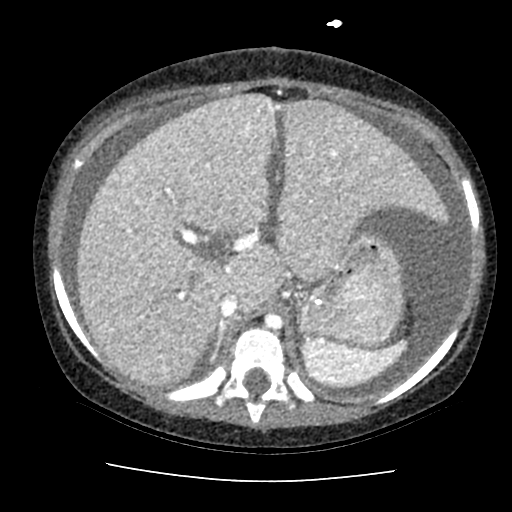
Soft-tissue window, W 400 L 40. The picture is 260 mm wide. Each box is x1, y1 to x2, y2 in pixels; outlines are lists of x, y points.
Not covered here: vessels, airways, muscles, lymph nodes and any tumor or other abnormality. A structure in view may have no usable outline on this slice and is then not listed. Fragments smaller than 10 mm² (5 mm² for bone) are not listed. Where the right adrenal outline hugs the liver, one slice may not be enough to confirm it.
CT, axial slice, boy aged 4, contrast-enhanced.
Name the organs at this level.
Liver, right adrenal gland, spinal canal, stomach and spleen.
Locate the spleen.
Outline [305, 337, 365, 349, 389, 346, 402, 338, 407, 340, 408, 345, 397, 361, 375, 379, 353, 387, 328, 388, 315, 382, 304, 369, 300, 341]; 9.8 cm².
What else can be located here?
Liver: outline [241, 93, 264, 94, 275, 105, 275, 127, 267, 169, 270, 185, 267, 218, 262, 225, 247, 233, 219, 232, 186, 223, 178, 230, 177, 240, 190, 252, 211, 260, 223, 260, 256, 243, 272, 246, 276, 242, 283, 185, 284, 105, 306, 98, 341, 106, 394, 141, 440, 196, 447, 209, 449, 224, 439, 225, 401, 207, 376, 210, 354, 230, 335, 265, 318, 281, 306, 283, 291, 274, 270, 297, 245, 315, 238, 312, 238, 296, 226, 295, 221, 300, 220, 315, 205, 351, 186, 381, 170, 387, 142, 385, 121, 374, 105, 359, 85, 325, 78, 300, 76, 273, 76, 249, 84, 216, 107, 173, 147, 134, 194, 108]; 152.9 cm²
Right adrenal gland: x1=209 y1=319 x2=224 y2=365
Spinal canal: x1=247 y1=372 x2=267 y2=391
Stomach: outline [361, 232, 385, 237, 401, 261, 405, 297, 397, 329, 386, 343, 378, 346, 357, 345, 301, 333, 300, 317, 306, 299, 334, 270, 354, 236]; 22.1 cm²
Bones: outline [55, 270, 58, 272, 62, 281, 63, 288, 76, 321, 88, 343, 96, 353, 96, 355, 84, 344, 76, 334, 62, 311, 54, 285]; outline [218, 367, 223, 368, 225, 375, 217, 386, 216, 391, 214, 393, 204, 397, 189, 400, 174, 400, 170, 398, 169, 395, 171, 393, 203, 381, 209, 377]; x1=217 y1=396 x2=222 y2=404; outline [253, 329, 265, 330, 273, 334, 279, 342, 282, 354, 281, 363, 284, 368, 281, 380, 286, 390, 286, 400, 275, 398, 264, 400, 262, 398, 263, 394, 271, 386, 271, 379, 269, 374, 259, 366, 254, 366, 247, 370, 241, 381, 248, 393, 247, 397, 226, 397, 224, 395, 224, 388, 232, 376, 231, 367, 236, 357, 234, 353, 236, 343, 245, 332]; x1=247 y1=403 x2=264 y2=421; x1=288 y1=372 x2=313 y2=401; outline [453, 332, 456, 333, 455, 337, 448, 350, 443, 357, 420, 380, 395, 397, 386, 401, 379, 401, 410, 378, 436, 352, 438, 348]; outline [464, 180, 466, 180, 469, 183, 478, 209, 478, 223, 476, 228, 473, 226, 471, 221, 466, 195, 462, 184]
Skin surface: outline [255, 47, 292, 48, 335, 56, 383, 74, 411, 89, 436, 107, 458, 130, 479, 166, 489, 196, 496, 238, 495, 284, 483, 336, 467, 375, 458, 388, 437, 405, 353, 439, 288, 449, 242, 448, 191, 441, 138, 425, 92, 403, 73, 387, 52, 351, 42, 321, 34, 280, 34, 222, 44, 177, 67, 134, 105, 97, 145, 74, 198, 56]